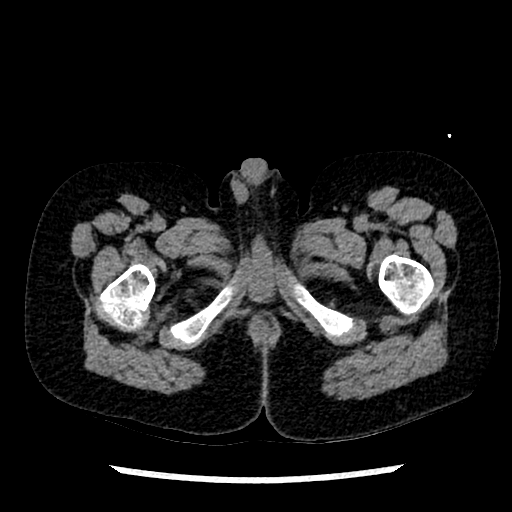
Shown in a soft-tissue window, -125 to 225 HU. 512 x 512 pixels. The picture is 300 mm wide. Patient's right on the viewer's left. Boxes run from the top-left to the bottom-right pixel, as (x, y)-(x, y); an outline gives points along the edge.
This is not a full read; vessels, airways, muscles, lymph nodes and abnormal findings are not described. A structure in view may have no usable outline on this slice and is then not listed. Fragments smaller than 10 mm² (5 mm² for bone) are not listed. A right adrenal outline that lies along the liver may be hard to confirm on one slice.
Axial CT, male aged 10.
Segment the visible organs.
Upper right femur: (100, 264)-(155, 328); area 8.0 cm². Gonad at (231, 180)-(247, 203); area 1.0 cm². Upper left femur at (379, 255)-(433, 313); area 7.8 cm². The remaining bones are at outline (225, 289) (228, 289) (229, 293) (227, 295) (223, 295) (219, 300) (223, 304) (223, 306) (211, 319) (196, 339) (190, 342) (185, 342) (173, 334) (172, 328) (175, 325) (191, 318) (205, 309); outline (299, 288) (305, 290) (322, 306) (348, 317) (351, 320) (351, 326) (346, 331) (339, 334) (334, 334) (327, 331) (314, 315) (303, 305) (301, 301) (303, 296). The body surface (skin) is at outline (390, 150) (427, 154) (455, 169) (477, 194) (495, 235) (500, 269) (497, 336) (477, 382) (459, 403) (372, 435) (306, 443) (282, 436) (263, 420) (224, 435) (197, 436) (109, 417) (64, 403) (37, 378) (28, 358) (24, 334) (30, 251) (46, 204) (55, 191) (77, 172) (110, 162) (164, 162) (186, 168) (214, 187) (242, 163) (260, 160) (304, 193) (333, 162) (356, 154).